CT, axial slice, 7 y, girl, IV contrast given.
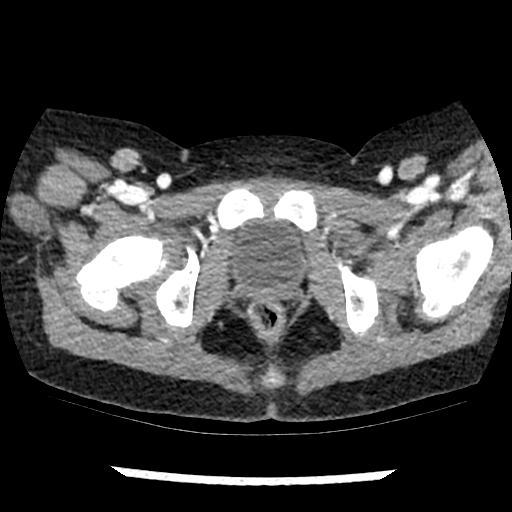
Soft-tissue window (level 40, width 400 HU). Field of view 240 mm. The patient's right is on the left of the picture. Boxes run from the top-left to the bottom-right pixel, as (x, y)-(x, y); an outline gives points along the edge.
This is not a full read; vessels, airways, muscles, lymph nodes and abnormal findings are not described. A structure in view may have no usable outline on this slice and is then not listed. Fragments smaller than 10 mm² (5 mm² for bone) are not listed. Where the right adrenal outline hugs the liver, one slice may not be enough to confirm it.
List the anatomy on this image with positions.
[{"structure": "urinary bladder", "location": ["outline (267, 219) (283, 220) (292, 226) (299, 238) (305, 264) (297, 276) (281, 285) (255, 288) (242, 283) (234, 276) (235, 245) (238, 233) (244, 224)"], "area": "9.1 cm²"},
{"structure": "rectum", "location": ["(248, 299)-(285, 343)"], "area": "2.7 cm²"},
{"structure": "right proximal femur", "location": ["outline (131, 236) (155, 238) (162, 244) (165, 261) (161, 270) (152, 278) (137, 279) (119, 287) (113, 310) (94, 307) (81, 295) (80, 284) (76, 278) (77, 272) (111, 242)"], "area": "8.8 cm²"},
{"structure": "left proximal femur", "location": ["outline (474, 227) (484, 230) (491, 240) (490, 253) (483, 268) (462, 302) (452, 303) (445, 314) (437, 317) (425, 314) (422, 303) (426, 296) (422, 292) (418, 276) (418, 253) (432, 244) (446, 242) (466, 229)"], "area": "9.7 cm²"},
{"structure": "other bones", "location": ["outline (188, 248) (191, 249) (197, 257) (199, 271) (193, 292) (192, 320) (189, 325) (182, 327) (171, 325) (166, 321) (156, 303) (156, 292) (175, 271) (182, 270) (185, 267) (188, 260)", "(218, 189)-(264, 229)", "(273, 190)-(316, 230)", "(338, 264)-(378, 333)"]},
{"structure": "skin surface", "location": ["outline (446, 105) (462, 109) (475, 126) (510, 207) (510, 302) (487, 362) (469, 385) (350, 419) (317, 423) (232, 423) (141, 413) (99, 403) (56, 389) (38, 379) (27, 367) (1, 302) (1, 209) (24, 149) (36, 126) (49, 112) (66, 109) (124, 119) (186, 145) (244, 135) (293, 135) (355, 148) (396, 124)"]}]